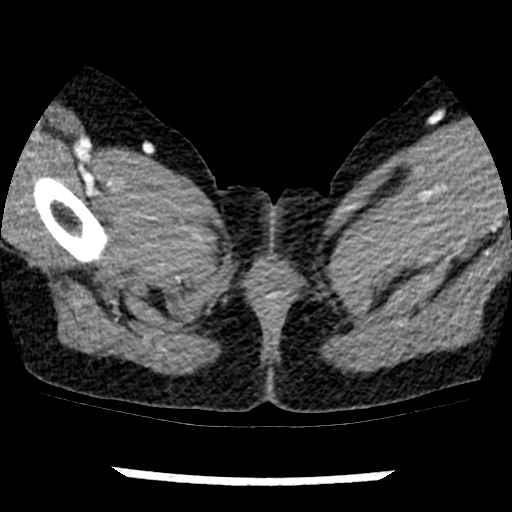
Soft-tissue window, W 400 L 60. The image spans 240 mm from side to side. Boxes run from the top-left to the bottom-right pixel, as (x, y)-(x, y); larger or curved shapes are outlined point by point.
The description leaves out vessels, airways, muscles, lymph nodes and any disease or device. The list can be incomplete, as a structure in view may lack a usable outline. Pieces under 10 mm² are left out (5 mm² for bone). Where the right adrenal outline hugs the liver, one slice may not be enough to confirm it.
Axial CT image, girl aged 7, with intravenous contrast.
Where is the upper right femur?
Outline (44, 177) (55, 180) (72, 193) (105, 231) (107, 236) (105, 244) (91, 260) (83, 262) (76, 258) (52, 236) (44, 225) (33, 196) (35, 184); area 7.9 cm².
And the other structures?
- Body surface (skin): outline (87, 70) (102, 72) (129, 89) (159, 119) (191, 143) (219, 180) (248, 184) (271, 192) (325, 185) (374, 124) (423, 85) (435, 82) (444, 86) (462, 106) (481, 136) (510, 208) (510, 301) (480, 373) (461, 385) (400, 403) (323, 414) (295, 413) (271, 406) (237, 413) (153, 408) (87, 397) (38, 378) (20, 353) (1, 301) (1, 207) (20, 157) (38, 122) (66, 85)